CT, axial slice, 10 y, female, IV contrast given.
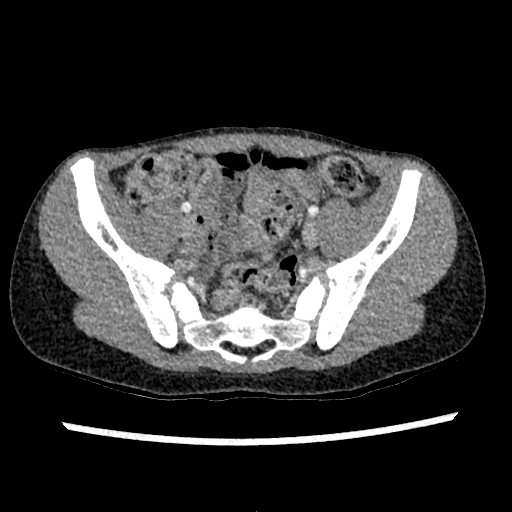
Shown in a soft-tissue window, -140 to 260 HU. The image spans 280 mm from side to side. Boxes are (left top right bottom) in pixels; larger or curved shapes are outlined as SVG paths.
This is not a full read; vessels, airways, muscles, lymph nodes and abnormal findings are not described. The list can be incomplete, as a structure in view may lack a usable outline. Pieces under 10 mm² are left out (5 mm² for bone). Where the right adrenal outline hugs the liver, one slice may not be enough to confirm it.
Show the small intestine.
Outline M252 146L283 157L316 156L315 167L325 184L324 193L318 201H306L289 185L274 181L268 189L270 202L256 224L260 236L275 251L274 260L266 264L250 255L233 257L221 265L208 284H203L194 276L190 263L176 253L178 240L190 236L197 225L190 211L192 204L187 189L196 166L193 153L222 149L243 151Z.
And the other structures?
Large intestine: outline M168 148L185 150L193 159V169L186 185L179 191L165 197L153 198L143 205L129 203L124 196L126 174L143 154L160 152Z; outline M289 252H294L298 256L296 270L298 283L293 289L280 294H265L248 287L236 302L219 310L209 307L210 293L222 279L228 262L255 260L264 266H270Z; (259 183 300 244); (318 154 368 199)
Skeleton: outline M85 157L93 161L97 192L117 234L136 253L174 271L161 292L169 301L172 286L180 282L195 298L201 316L211 323L241 307L257 309L272 320L288 321L294 316L298 296L317 277L325 293L317 314L307 322L310 328L307 340L292 350L278 349L266 360L253 361L274 349L277 342L266 338L254 345L243 346L224 339L218 344L220 348L245 358L242 363L227 360L213 349L201 350L187 341L184 333L186 324L171 304L177 325V341L171 347L158 342L137 306L123 272L81 221L70 168Z; outline M406 169L421 173L410 228L401 243L373 273L339 340L330 348L322 349L316 341V332L330 291V279L326 270L354 256L376 236L391 211L402 172Z
Outer skin contour: outline M221 126L297 128L366 148L411 154L430 164L461 203L481 256L485 303L479 327L471 341L455 355L428 367L354 391L309 396L246 392L157 395L86 377L34 356L14 327L9 305V282L22 224L34 197L51 172L80 150L125 146Z